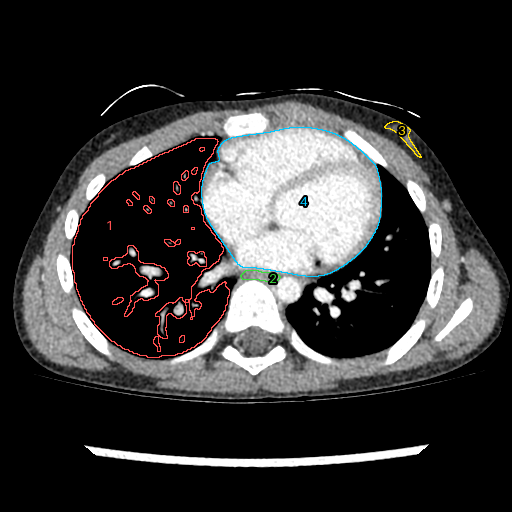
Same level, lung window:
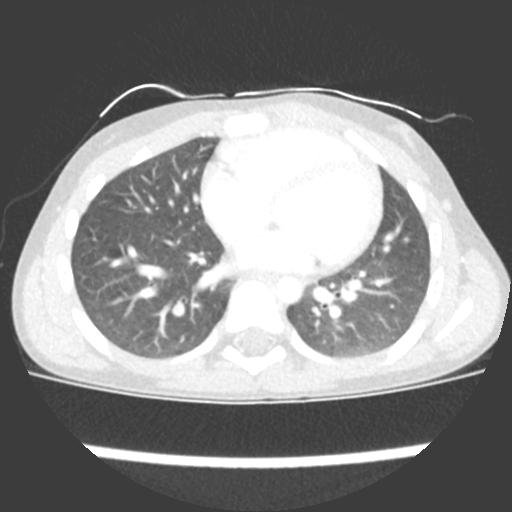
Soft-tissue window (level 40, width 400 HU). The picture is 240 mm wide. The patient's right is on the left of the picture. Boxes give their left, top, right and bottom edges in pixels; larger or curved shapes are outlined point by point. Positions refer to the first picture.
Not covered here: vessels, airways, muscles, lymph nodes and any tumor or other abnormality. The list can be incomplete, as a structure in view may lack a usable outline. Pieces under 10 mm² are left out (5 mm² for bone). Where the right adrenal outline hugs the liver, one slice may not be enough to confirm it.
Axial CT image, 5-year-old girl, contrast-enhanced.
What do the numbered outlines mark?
1: right lung
2: esophagus
3: left nipple region
4: heart
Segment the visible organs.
[{"structure": "right lung", "location": ["outline (195, 138) (215, 138) (218, 141) (203, 168) (199, 191) (191, 198) (200, 206) (203, 220) (221, 243) (223, 251) (218, 261) (204, 269) (191, 287) (191, 315) (201, 305) (194, 300) (199, 292) (207, 289) (212, 292) (225, 281) (229, 295) (223, 314) (201, 342) (175, 355) (147, 357) (117, 345) (94, 324) (74, 282) (72, 245) (82, 215) (111, 180) (125, 170) with a hole (129, 245) (138, 252) (140, 262) (159, 265) (168, 276) (155, 281) (158, 285) (156, 296) (138, 299) (125, 316) (130, 296) (148, 281) (130, 263) (116, 268) (109, 265) (112, 259) (125, 255) with a hole (189, 251) (202, 251) (206, 265) (200, 266) (196, 262) (190, 265) (187, 262) with a hole (180, 297) (186, 312) (179, 318) (171, 313) (166, 315) (167, 337) (163, 338) (157, 333) (159, 317) (155, 314)"]},
{"structure": "right nipple region", "location": ["left=101, top=130, right=121, bottom=147"]},
{"structure": "heart", "location": ["outline (289, 127) (317, 128) (345, 138) (375, 164) (379, 176) (381, 207) (375, 232) (354, 258) (324, 275) (305, 276) (240, 266) (210, 225) (203, 209) (201, 186) (204, 173) (209, 163) (219, 159) (217, 150) (224, 140)"]},
{"structure": "spinal canal", "location": ["left=239, top=327, right=269, bottom=355"]},
{"structure": "esophagus", "location": ["left=240, top=270, right=280, bottom=283"]},
{"structure": "left lung", "location": ["outline (306, 297) (309, 297) (314, 301) (309, 309) (315, 317) (313, 326) (316, 333) (319, 331) (318, 327) (320, 325) (320, 317) (324, 313) (329, 317) (331, 324) (329, 329) (333, 337) (334, 346) (334, 349) (331, 353) (325, 353) (309, 345) (302, 338) (286, 314) (286, 311) (290, 306) (297, 304)", "outline (382, 170) (407, 193) (421, 217) (429, 243) (429, 278) (409, 326) (392, 343) (384, 346) (366, 344) (366, 340) (356, 332) (359, 344) (351, 347) (342, 345) (343, 340) (337, 333) (342, 332) (345, 326) (356, 330) (352, 321) (342, 320) (343, 305) (355, 302) (361, 292) (396, 297) (388, 289) (381, 289) (393, 279) (387, 275) (371, 278) (367, 277) (364, 269) (357, 269) (348, 279) (336, 279) (338, 273) (368, 249) (380, 227) (384, 215) with a hole (400, 221) (402, 228) (385, 254) (381, 250) (383, 237)"]},
{"structure": "left nipple region", "location": ["outline (392, 121) (398, 121) (410, 129) (408, 136) (421, 157) (417, 156) (396, 132) (384, 127) (387, 123)"]},
{"structure": "bones", "location": ["left=56, top=255, right=72, bottom=292", "left=64, top=210, right=78, bottom=238", "outline (74, 309) (81, 311) (103, 336) (107, 344) (107, 354) (103, 353) (93, 346) (80, 331) (73, 318) (72, 312)", "left=86, top=174, right=105, bottom=199", "left=130, top=147, right=151, bottom=164", "outline (215, 331) (216, 339) (208, 350) (190, 359) (172, 362) (175, 359) (201, 346)", "outline (228, 346) (235, 349) (244, 358) (263, 357) (277, 346) (280, 346) (283, 349) (285, 355) (281, 360) (274, 362) (255, 374) (252, 374) (235, 362) (227, 359) (223, 355) (224, 350)", "left=224, top=113, right=266, bottom=135", "left=225, top=280, right=283, bottom=332", "outline (292, 333) (295, 333) (297, 337) (308, 348) (329, 359) (330, 362) (323, 363) (301, 353) (292, 343)", "outline (349, 130) (354, 132) (373, 147) (385, 160) (386, 164) (382, 165) (374, 161) (358, 146) (354, 144) (345, 135) (346, 132)", "outline (420, 320) (424, 321) (424, 328) (415, 343) (394, 362) (386, 363) (385, 362) (388, 357) (388, 352) (390, 349)", "left=407, top=181, right=425, bottom=211", "left=427, top=268, right=444, bottom=307", "left=429, top=223, right=442, bottom=256", "outline (468, 298) (472, 302) (471, 311) (439, 341) (436, 340) (436, 336) (446, 326) (460, 305)"]},
{"structure": "skin surface", "location": ["outline (297, 91) (341, 98) (379, 110) (406, 124) (430, 148) (510, 276) (510, 301) (491, 343) (466, 364) (431, 379) (348, 397) (284, 401) (210, 402) (133, 395) (70, 379) (39, 364) (24, 346) (16, 327) (13, 311) (15, 277) (34, 225) (58, 179) (77, 152) (108, 126) (161, 106) (202, 100) (257, 98)"]}]